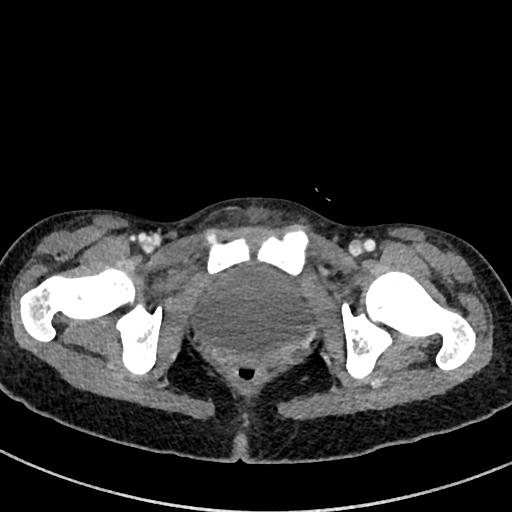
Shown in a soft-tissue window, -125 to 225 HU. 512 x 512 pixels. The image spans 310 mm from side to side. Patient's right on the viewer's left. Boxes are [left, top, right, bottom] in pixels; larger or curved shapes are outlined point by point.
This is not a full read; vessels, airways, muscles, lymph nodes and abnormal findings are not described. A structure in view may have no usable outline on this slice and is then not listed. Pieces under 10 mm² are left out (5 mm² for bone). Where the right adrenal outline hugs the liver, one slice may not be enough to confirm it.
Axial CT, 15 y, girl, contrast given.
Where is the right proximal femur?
Outline 110,270 121,271 133,283 133,295 126,303 95,317 71,317 58,310 50,321 55,335 48,341 35,338 27,330 20,309 21,298 25,293 53,277 82,279.
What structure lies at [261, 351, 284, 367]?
Uterus and cervix.
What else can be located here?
Urinary bladder: outline 251,262 278,268 295,281 310,317 309,331 302,340 262,351 233,352 211,345 196,330 194,308 208,286 226,270
Rectum: [229, 362, 263, 385]
Left proximal femur: outline 394,272 414,279 438,306 458,314 471,328 475,336 474,345 461,364 450,369 442,369 437,364 436,356 444,342 440,332 411,335 378,321 370,314 367,309 370,286 380,276
Other bones: [116, 305, 161, 374]; [208, 236, 248, 273]; [258, 231, 307, 274]; outline 345,303 354,317 363,314 368,321 385,331 391,339 391,343 376,358 371,371 362,378 354,377 346,367 347,344 342,316 342,306
Outer skin contour: outline 239,197 290,200 332,220 356,226 389,223 428,226 457,236 471,245 510,289 510,407 449,433 358,457 314,463 256,465 201,461 121,445 62,425 1,393 0,258 30,227 54,214 85,209 116,210 152,220 172,221 216,202